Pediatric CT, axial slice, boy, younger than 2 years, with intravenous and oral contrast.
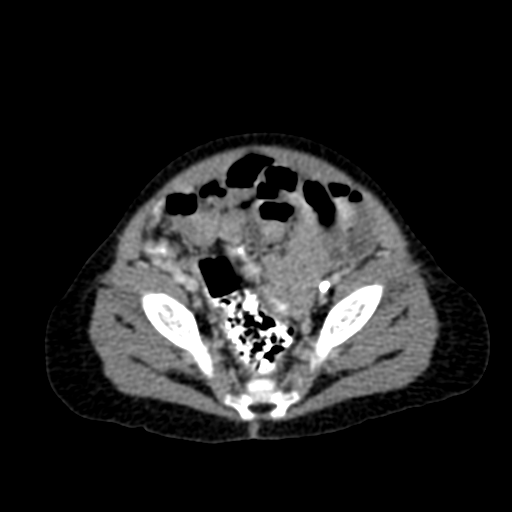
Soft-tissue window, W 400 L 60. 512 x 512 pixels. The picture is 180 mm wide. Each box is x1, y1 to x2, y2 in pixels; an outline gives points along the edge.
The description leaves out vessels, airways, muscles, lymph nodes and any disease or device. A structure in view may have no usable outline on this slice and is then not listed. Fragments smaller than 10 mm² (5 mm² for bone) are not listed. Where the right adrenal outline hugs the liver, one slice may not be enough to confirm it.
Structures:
| Label | Position |
|---|---|
| Small intestine | outline [245, 152, 260, 152, 302, 173, 352, 185, 366, 199, 377, 224, 378, 241, 374, 251, 363, 259, 339, 265, 325, 273, 317, 282, 311, 306, 300, 318, 284, 317, 267, 305, 262, 297, 260, 267, 239, 244, 219, 239, 211, 245, 200, 246, 179, 234, 171, 235, 168, 238, 178, 242, 181, 252, 187, 257, 188, 270, 182, 269, 173, 259, 145, 255, 143, 251, 146, 224, 153, 206, 163, 194, 211, 177] |
| Large intestine | outline [236, 246, 242, 248, 257, 267, 259, 273, 258, 293, 254, 298, 234, 301, 222, 308, 213, 308, 206, 299, 189, 260, 198, 254, 219, 253] |
| Rectum | outline [245, 301, 263, 305, 293, 326, 293, 341, 279, 371, 274, 375, 249, 377, 243, 373, 220, 330, 219, 321, 223, 312, 230, 306] |
| Skeleton | outline [148, 293, 163, 293, 180, 303, 192, 314, 201, 342, 206, 347, 211, 360, 212, 370, 210, 376, 202, 370, 194, 357, 186, 349, 169, 340, 152, 324, 143, 308, 142, 299]; outline [261, 379, 272, 382, 272, 392, 280, 392, 284, 395, 290, 395, 293, 392, 296, 392, 298, 398, 286, 408, 282, 416, 275, 417, 271, 415, 271, 413, 277, 407, 275, 403, 267, 399, 256, 399, 247, 406, 247, 409, 253, 414, 253, 416, 251, 418, 243, 418, 232, 405, 225, 402, 226, 397, 228, 395, 231, 398, 231, 401, 234, 402, 243, 395, 251, 396, 253, 394, 249, 391, 248, 384, 254, 380]; outline [375, 284, 381, 286, 381, 295, 367, 321, 356, 332, 334, 346, 322, 360, 312, 366, 312, 358, 318, 357, 315, 345, 332, 308, 356, 290] |
| Outer skin contour | outline [246, 132, 283, 132, 310, 138, 352, 160, 380, 185, 438, 264, 475, 297, 483, 310, 489, 328, 489, 357, 477, 382, 469, 390, 442, 401, 322, 435, 223, 443, 175, 439, 140, 428, 87, 419, 70, 410, 58, 398, 48, 382, 44, 361, 46, 323, 55, 303, 134, 197, 157, 172, 199, 144] |